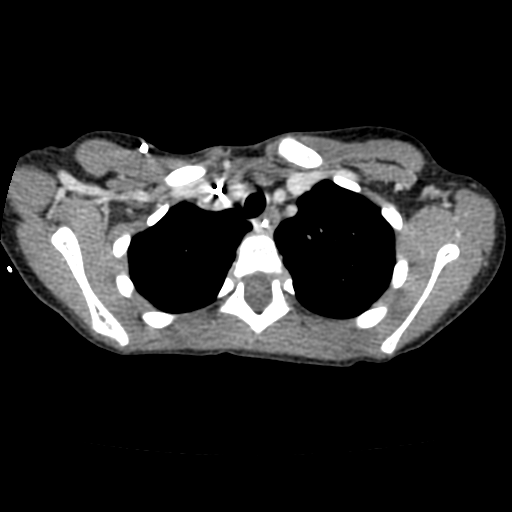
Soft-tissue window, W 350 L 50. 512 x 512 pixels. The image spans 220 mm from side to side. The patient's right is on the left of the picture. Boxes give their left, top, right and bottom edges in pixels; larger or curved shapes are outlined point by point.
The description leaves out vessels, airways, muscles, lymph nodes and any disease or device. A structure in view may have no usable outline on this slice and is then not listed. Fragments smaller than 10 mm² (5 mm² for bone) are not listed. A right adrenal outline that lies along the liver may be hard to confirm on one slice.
Transverse CT slice, girl aged 4, IV and oral contrast given.
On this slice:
[{"structure": "right lung", "location": ["outline (179, 204) (188, 204) (204, 212) (235, 211) (249, 228) (235, 246) (233, 258) (215, 296) (208, 303) (192, 309) (167, 311) (136, 286) (130, 272) (128, 252) (137, 236) (155, 226)"]},
{"structure": "spinal canal", "location": ["left=244, top=276, right=272, bottom=308"]},
{"structure": "esophagus", "location": ["left=254, top=206, right=278, bottom=231"]},
{"structure": "left lung", "location": ["outline (322, 179) (329, 179) (372, 200) (393, 229) (396, 239) (396, 259) (388, 288) (368, 309) (343, 320) (320, 317) (301, 306) (276, 245) (279, 222) (295, 211) (297, 198)"]},
{"structure": "bones", "location": ["outline (62, 227) (68, 228) (75, 236) (87, 282) (98, 300) (125, 332) (128, 339) (127, 343) (122, 345) (115, 338) (94, 329) (90, 310) (82, 289) (65, 258) (51, 242) (51, 237)", "left=113, top=234, right=129, bottom=257", "left=116, top=275, right=132, bottom=296", "left=143, top=311, right=172, bottom=327", "left=147, top=204, right=168, bottom=225", "left=165, top=166, right=202, bottom=190", "left=219, top=278, right=233, bottom=296", "outline (276, 279) (279, 281) (281, 293) (288, 310) (259, 332) (256, 332) (248, 323) (237, 315) (221, 310) (221, 308) (236, 290) (237, 285) (241, 282) (243, 284) (244, 301) (254, 313) (258, 315) (261, 314) (272, 302) (272, 282)", "left=234, top=235, right=280, bottom=277", "left=279, top=138, right=321, bottom=168", "left=334, top=174, right=359, bottom=191", "left=357, top=306, right=386, bottom=327", "outline (446, 244) (454, 244) (457, 246) (459, 250) (457, 257) (447, 262) (441, 268) (429, 293) (410, 322) (401, 333) (394, 348) (390, 352) (382, 350) (382, 344) (405, 321) (422, 296) (430, 280) (437, 253)", "left=382, top=207, right=402, bottom=229", "left=393, top=259, right=407, bottom=287"]},
{"structure": "skin surface", "location": ["outline (354, 126) (388, 127) (411, 135) (441, 163) (482, 184) (494, 197) (509, 228) (505, 253) (480, 296) (428, 341) (392, 359) (322, 366) (235, 355) (116, 353) (83, 337) (43, 303) (1, 250) (2, 204) (18, 164) (35, 149) (68, 142) (91, 132) (114, 131) (137, 136) (168, 150) (185, 152) (252, 143) (287, 132)"]}]